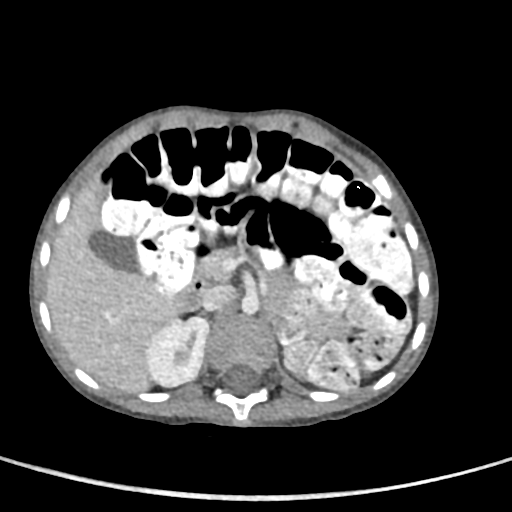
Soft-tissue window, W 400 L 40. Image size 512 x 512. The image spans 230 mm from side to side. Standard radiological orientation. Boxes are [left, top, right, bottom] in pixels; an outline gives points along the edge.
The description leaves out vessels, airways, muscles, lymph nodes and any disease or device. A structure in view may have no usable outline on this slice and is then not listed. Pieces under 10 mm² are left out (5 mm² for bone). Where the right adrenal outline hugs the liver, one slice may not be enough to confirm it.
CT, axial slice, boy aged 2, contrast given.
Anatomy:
- Liver: outline 91,179 99,184 101,207 98,226 85,236 88,253 110,270 144,279 169,300 177,314 153,333 143,349 152,384 141,392 118,389 82,370 60,346 50,321 47,290 52,250 73,199
- Gallbladder: [86, 229, 142, 276]
- Large intestine: outline 218,124 283,128 335,150 355,166 393,212 412,260 414,286 407,296 412,323 394,357 377,371 363,375 355,389 335,391 314,384 280,348 276,324 297,285 292,265 273,241 269,227 269,202 264,196 233,188 221,195 199,192 195,196 194,217 199,237 193,247 194,266 187,283 171,296 145,277 136,237 114,233 102,225 103,194 98,174 118,151 138,137 161,128
- Right kidney: outline 191,317 203,318 209,325 199,373 194,379 181,385 161,386 150,374 145,348 151,337 170,320 174,318 186,320
- Duodenum: outline 200,241 210,246 212,250 209,254 199,259 197,263 197,270 200,275 205,280 211,282 212,285 203,291 201,295 201,305 198,309 180,313 174,307 173,298 174,295 184,288 192,278 196,261 194,249
- Small intestine: outline 231,190 255,194 266,200 267,228 271,241 293,272 294,288 273,327 268,324 262,307 265,286 260,267 243,255 237,246 213,247 201,236 196,218 197,195 221,197
- Pancreas: outline 226,247 235,247 238,250 238,254 236,256 226,257 221,262 221,270 225,274 231,274 230,277 226,281 222,282 216,282 205,278 199,269 200,261 204,257 210,255 216,249
- Spinal canal: [222, 361, 261, 395]
- Left kidney: [283, 358, 297, 373]
- Bones: [40, 245, 49, 263]; [40, 305, 49, 326]; [56, 199, 69, 220]; [77, 370, 95, 386]; [142, 394, 166, 401]; outline 260,391 263,391 265,393 264,399 256,402 249,409 247,415 243,419 238,418 228,405 217,399 218,392 222,392 236,398 243,399 251,394; [312, 392, 335, 401]; [373, 176, 390, 197]; [376, 373, 393, 387]; [406, 225, 417, 247]; [412, 324, 424, 347]; [418, 274, 427, 294]
- Skin surface: outline 181,105 233,112 276,109 304,112 365,144 395,175 413,204 431,245 437,271 438,303 434,331 421,362 389,397 358,413 310,425 248,428 172,425 139,419 95,403 76,390 55,366 39,339 29,297 32,251 46,209 67,176 109,134 139,116